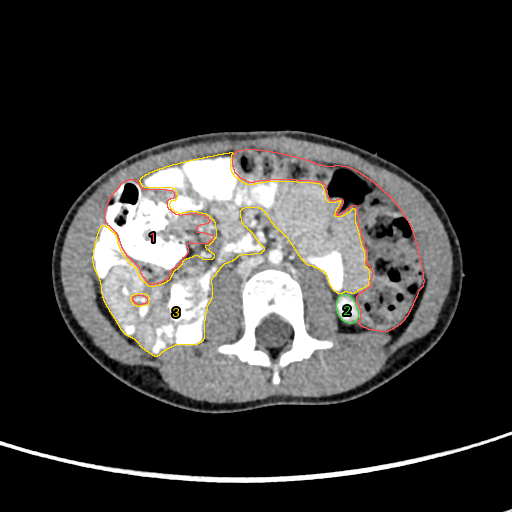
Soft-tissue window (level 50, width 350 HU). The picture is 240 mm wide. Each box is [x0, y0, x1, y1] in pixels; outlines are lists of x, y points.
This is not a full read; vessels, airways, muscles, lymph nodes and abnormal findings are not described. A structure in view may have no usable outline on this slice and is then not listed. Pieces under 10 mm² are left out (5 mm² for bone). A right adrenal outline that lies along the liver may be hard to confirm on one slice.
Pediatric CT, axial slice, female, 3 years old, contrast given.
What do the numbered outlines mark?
1: large bowel
2: left kidney
3: small bowel
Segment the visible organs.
- Small bowel: outline 229,152 233,153 231,171 247,184 266,181 319,183 329,202 341,201 335,211 336,216 354,208 364,250 364,265 369,269 368,285 354,293 337,293 330,286 326,274 300,258 263,210 245,207 240,211 241,221 264,250 239,255 225,263 212,278 212,298 207,306 201,342 176,344 154,356 120,329 103,300 92,262 98,230 104,225 114,232 121,251 149,286 168,280 186,258 198,255 211,259 214,255 205,245 216,236 214,221 205,213 174,211 169,206 177,196 173,188 144,187 139,180 165,166 with a hole 137,293 146,294 148,303 135,305 130,298
- Large bowel: outline 128,179 136,180 143,189 172,190 174,197 167,201 169,209 180,215 201,214 210,220 199,225 196,231 211,234 213,238 208,243 188,243 187,254 171,270 168,278 158,283 150,284 145,280 122,249 117,234 104,219 110,196; [132, 295, 147, 304]; outline 244,149 282,153 326,166 350,167 373,181 394,200 413,231 424,279 408,315 400,324 388,331 380,331 358,323 360,309 356,296 370,285 372,271 366,263 367,252 356,206 352,205 337,215 343,201 330,200 322,182 295,179 248,182 240,178 234,172 232,157 236,151
- Left kidney: outline 341,294 349,295 353,299 357,307 358,317 352,323 345,322 337,313 336,301
- Bone: outline 268,270 277,270 297,282 306,333 315,340 330,342 330,347 317,348 307,358 280,365 282,355 293,346 295,332 288,320 277,312 270,311 254,328 253,348 268,357 269,365 250,364 242,361 234,353 228,354 219,350 221,346 235,344 243,337 244,286 253,276
- Body surface (skin): outline 254,130 294,130 335,138 388,160 424,184 442,205 457,236 463,269 459,299 444,333 422,357 389,381 357,398 334,404 280,405 238,413 182,409 123,383 78,343 62,317 54,293 54,243 62,221 81,193 126,158 187,136